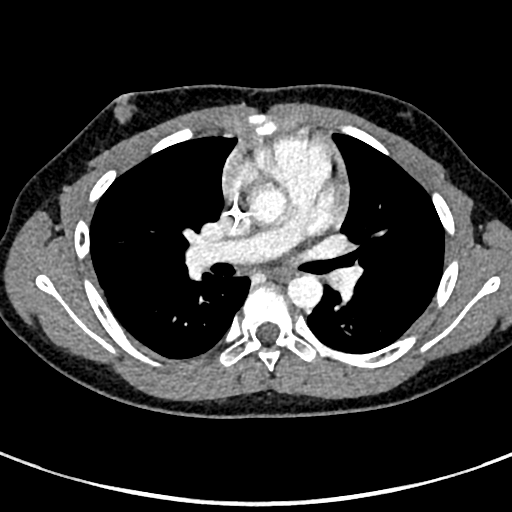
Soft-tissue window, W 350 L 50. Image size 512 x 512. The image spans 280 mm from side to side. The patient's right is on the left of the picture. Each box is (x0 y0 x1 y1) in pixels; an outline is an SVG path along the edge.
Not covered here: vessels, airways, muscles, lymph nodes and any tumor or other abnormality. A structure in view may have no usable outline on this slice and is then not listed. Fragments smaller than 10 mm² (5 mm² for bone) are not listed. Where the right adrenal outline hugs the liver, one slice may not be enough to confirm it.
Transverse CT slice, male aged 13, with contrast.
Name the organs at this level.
Right lung, heart, thymus, vertebral canal, esophagus and left lung.
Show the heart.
Outline M292 134L330 139L342 160L348 183V204L339 227L335 251L329 258L321 260L244 261L231 250L221 226L228 198L229 175L244 155L265 140Z; area 41.1 cm².
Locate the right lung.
Outline M200 138H232L234 143L221 166L219 185L223 202L217 218L203 221L198 230L189 225L181 229L187 242L183 250L187 278L190 282H202L205 274L219 275L212 270L215 264H226L233 270L231 278H246L249 286L231 322L208 349L188 357H169L131 333L114 312L94 266L90 229L102 197L121 176L171 146Z with a hole M200 294L211 302L199 306L197 297Z; area 65.9 cm².
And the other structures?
Thymus: outline M253 134L262 135L264 138L259 143L245 151L234 163L226 176L223 178L222 176L224 165L241 138L245 135Z; area 1.7 cm²
Vertebral canal: (256 322 279 343)
Esophagus: (264 266 293 284); area 1.3 cm²
Left lung: outline M337 134L370 146L410 176L429 197L443 229L441 275L429 302L390 343L362 353L327 345L308 324V317L322 300L326 288L339 295V302L333 306V311L337 312L353 299L356 285L364 273L357 258L350 265L323 273H313L302 267L310 262L345 256L361 245L342 230L350 207L351 186L346 162L334 140Z with a hole M386 227L388 230L382 236L371 239L368 236L372 231Z; area 51.7 cm²
Bone: outline M39 275H44L48 278L61 299L76 317L90 331L109 344L113 348V352L105 348L89 335L73 319L64 306L53 295L40 289L37 286L35 280Z; (74 221 89 257); outline M86 281H88L98 293L130 345L143 356L157 363L158 365H153L151 363L135 357L120 346L107 332L93 310L88 299L85 289Z; outline M109 171L115 172L113 180L96 199L92 201L90 200V193L93 187L98 180Z; outline M185 129H188L191 133V136L189 138L168 145L157 151H152L154 146L161 140Z; outline M260 288L269 289L283 299L291 320L292 334L315 351V355L310 361L300 357L285 344L278 345L276 340L280 334V328L276 323L269 320L261 322L255 329V337L260 343L257 349L243 355L228 366L220 361V356L244 337L242 331V321L245 317L244 306L249 296Z; (226 317 240 341); (250 115 265 123); (256 122 275 134); (259 351 279 370); outline M300 316L313 336L324 347L335 352L354 355L369 354L407 338L413 337L414 342L403 354L388 364L372 368L360 367L342 361L331 355H321L316 347L297 331L296 323Z; outline M349 126L356 128L371 136L385 148L387 153H384L369 143L343 130L345 127Z; outline M494 276L498 277L500 280L497 289L483 295L476 300L460 320L443 337L427 349L422 351L421 348L426 343L442 333L456 319L483 287L484 284Z; outline M434 194L439 195L448 207L453 220V233H450L448 231L440 219L433 202Z; outline M453 262L457 263V277L448 298L442 305H439L437 299L438 288L444 272Z
Body surface (skin): outline M190 84L242 87L346 84L388 94L430 116L488 176L510 192V349L466 375L398 405L341 415L283 419H204L150 411L91 391L43 361L2 325L0 319L1 229L8 221L20 191L119 96Z